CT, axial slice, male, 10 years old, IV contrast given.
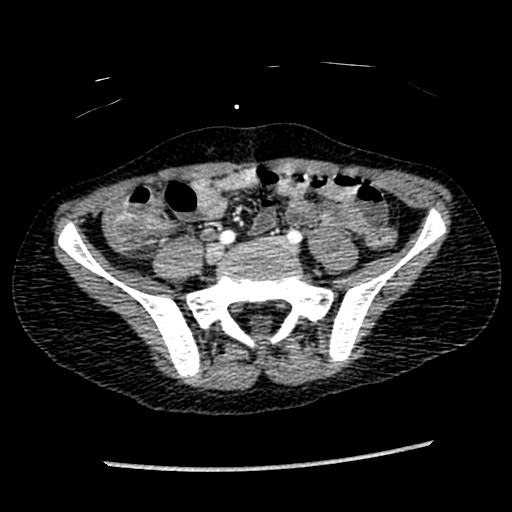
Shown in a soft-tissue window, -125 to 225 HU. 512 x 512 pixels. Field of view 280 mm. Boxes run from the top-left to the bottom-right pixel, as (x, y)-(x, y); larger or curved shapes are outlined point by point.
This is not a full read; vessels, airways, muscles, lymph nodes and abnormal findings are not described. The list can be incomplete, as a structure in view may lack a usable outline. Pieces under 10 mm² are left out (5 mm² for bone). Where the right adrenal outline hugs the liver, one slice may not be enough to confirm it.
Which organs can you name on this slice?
Large intestine and small intestine.
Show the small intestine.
Outline (256, 164) (289, 174) (352, 174) (368, 178) (383, 192) (389, 220) (371, 226) (361, 236) (330, 224) (294, 227) (284, 221) (288, 201) (282, 199) (277, 211) (278, 225) (258, 235) (248, 235) (256, 216) (258, 192) (241, 188) (228, 193) (227, 208) (219, 219) (196, 222) (190, 231) (171, 236) (167, 233) (172, 216) (161, 198) (161, 188) (167, 181) (212, 178).
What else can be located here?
- Large intestine: outline (142, 182) (151, 185) (159, 197) (167, 217) (166, 229) (146, 251) (136, 254) (120, 254) (108, 244) (102, 225) (102, 212) (110, 203); (364, 225)-(398, 248)
- Skeleton: outline (69, 223) (73, 224) (86, 249) (105, 272) (139, 292) (150, 296) (166, 297) (174, 302) (197, 349) (199, 366) (194, 374) (184, 376) (179, 373) (155, 321) (140, 302) (118, 285) (81, 264) (61, 247) (58, 239); outline (223, 277) (234, 282) (272, 282) (293, 277) (308, 286) (330, 290) (332, 300) (320, 318) (314, 321) (306, 316) (299, 316) (290, 331) (275, 342) (271, 339) (292, 310) (288, 301) (281, 298) (233, 301) (226, 310) (252, 341) (253, 344) (249, 345) (227, 333) (219, 319) (207, 327) (202, 327) (186, 299) (193, 292) (216, 285); outline (432, 209) (439, 214) (445, 231) (401, 265) (385, 281) (367, 308) (349, 354) (345, 359) (333, 359) (329, 351) (330, 340) (334, 320) (346, 293) (351, 288) (385, 273) (405, 257) (420, 236)
- Outer skin contour: outline (276, 122) (300, 124) (353, 146) (434, 167) (463, 189) (493, 238) (501, 270) (495, 311) (474, 339) (383, 382) (331, 395) (302, 407) (242, 416) (202, 416) (147, 408) (66, 370) (33, 342) (22, 327) (14, 307) (12, 276) (22, 240) (49, 198) (184, 132) (210, 126)